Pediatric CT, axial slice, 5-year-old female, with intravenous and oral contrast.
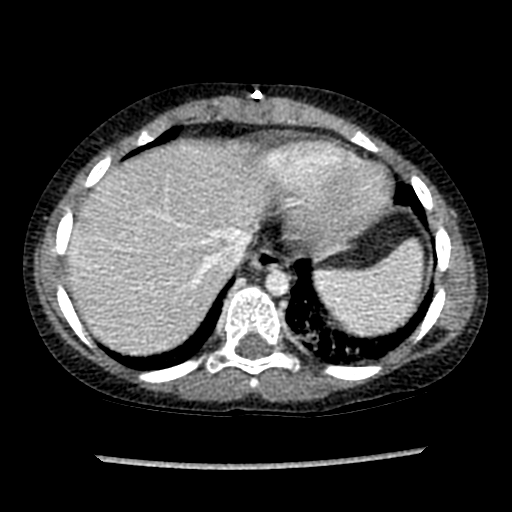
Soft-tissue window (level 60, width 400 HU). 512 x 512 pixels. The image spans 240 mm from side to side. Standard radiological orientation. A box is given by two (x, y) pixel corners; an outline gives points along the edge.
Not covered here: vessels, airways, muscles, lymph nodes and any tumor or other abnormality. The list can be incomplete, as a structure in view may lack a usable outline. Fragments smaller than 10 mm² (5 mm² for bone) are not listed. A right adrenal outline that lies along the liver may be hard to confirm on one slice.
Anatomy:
[{"structure": "vertebral canal", "location": ["outline (250, 335) (258, 335) (267, 341) (268, 349) (263, 356) (258, 358) (245, 358) (239, 354) (238, 344) (243, 338)"]},
{"structure": "right lung", "location": ["(121, 358)-(140, 367)", "(158, 129)-(175, 142)", "(185, 317)-(213, 353)"]},
{"structure": "left lung", "location": ["outline (302, 259) (308, 259) (311, 263) (312, 284) (331, 327) (351, 336) (372, 338) (393, 332) (411, 318) (417, 318) (414, 330) (398, 346) (378, 359) (363, 359) (348, 364) (321, 361) (305, 345) (309, 338) (294, 332) (286, 321) (289, 293) (296, 278) (294, 264)", "outline (401, 183) (411, 187) (421, 205) (423, 211) (422, 215) (418, 214) (408, 203) (400, 203) (396, 200) (396, 190) (398, 185)"]},
{"structure": "heart", "location": ["outline (304, 138) (331, 140) (351, 148) (383, 167) (392, 178) (395, 189) (391, 201) (382, 211) (340, 243) (312, 252) (290, 253) (283, 242) (267, 155) (284, 142)"]},
{"structure": "esophagus", "location": ["outline (260, 249) (267, 249) (276, 252) (287, 257) (289, 261) (284, 267) (278, 269) (259, 269) (254, 267) (248, 258) (255, 251)"]},
{"structure": "liver", "location": ["outline (186, 139) (211, 139) (255, 148) (270, 187) (265, 214) (254, 231) (240, 233) (226, 242) (223, 256) (232, 273) (190, 336) (173, 348) (148, 355) (108, 349) (88, 332) (72, 299) (68, 256) (75, 222) (90, 194) (116, 165) (161, 144)"]},
{"structure": "spleen", "location": ["outline (412, 238) (419, 242) (423, 250) (424, 264) (417, 303) (408, 315) (397, 325) (374, 333) (359, 333) (337, 322) (318, 295) (313, 274) (322, 270) (357, 270) (373, 266)"]},
{"structure": "bone", "location": ["outline (68, 211) (71, 214) (72, 218) (72, 230) (70, 232) (70, 237) (67, 242) (65, 250) (62, 253) (59, 253) (52, 250) (56, 245) (56, 234) (59, 223) (62, 218) (68, 213)", "outline (59, 286) (67, 295) (77, 316) (81, 327) (81, 331) (85, 333) (84, 337) (89, 343) (83, 341) (75, 332) (60, 309) (57, 299) (57, 293) (60, 289)", "(85, 156)-(109, 185)", "(137, 131)-(152, 144)", "outline (187, 362) (198, 363) (192, 370) (174, 379) (161, 382) (152, 382) (142, 378) (144, 374) (170, 368)", "outline (249, 287) (256, 287) (273, 303) (280, 324) (278, 337) (274, 343) (270, 343) (256, 329) (248, 329) (234, 346) (234, 353) (250, 360) (282, 353) (298, 360) (299, 366) (296, 369) (271, 366) (258, 373) (250, 373) (235, 365) (227, 365) (214, 372) (207, 368) (210, 356) (225, 346) (227, 332) (224, 317) (228, 314) (227, 309) (233, 294)", "(251, 380)-(256, 385)", "outline (333, 366) (375, 366) (378, 369) (375, 373) (368, 377) (359, 380) (345, 380) (329, 374) (327, 372) (327, 370)", "(351, 132)-(377, 150)", "(411, 177)-(432, 208)", "outline (440, 289) (443, 291) (445, 297) (444, 304) (439, 313) (440, 314) (429, 329) (419, 339) (416, 339) (421, 330) (422, 324) (430, 305)", "outline (441, 227) (449, 238) (451, 246) (450, 257) (448, 260) (449, 265) (443, 269) (438, 266) (438, 257) (436, 252) (436, 235)"]},
{"structure": "body surface (skin)", "location": ["outline (200, 82) (295, 84) (338, 92) (383, 113) (432, 153) (471, 212) (483, 244) (488, 274) (487, 304) (481, 325) (471, 346) (451, 371) (413, 391) (324, 413) (302, 416) (246, 412) (194, 415) (149, 409) (108, 396) (82, 383) (55, 359) (33, 321) (23, 281) (26, 231) (42, 192) (74, 148) (108, 118) (155, 92)"]}]